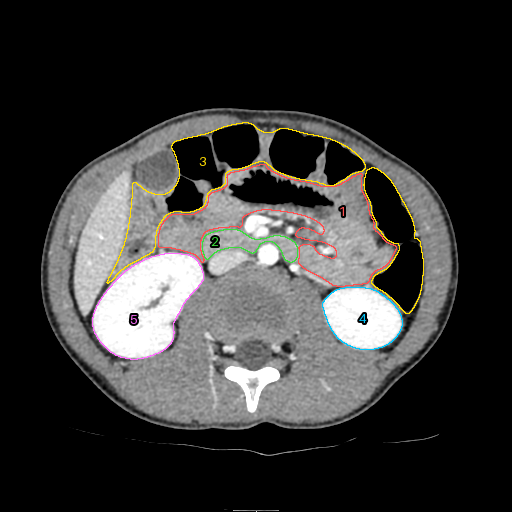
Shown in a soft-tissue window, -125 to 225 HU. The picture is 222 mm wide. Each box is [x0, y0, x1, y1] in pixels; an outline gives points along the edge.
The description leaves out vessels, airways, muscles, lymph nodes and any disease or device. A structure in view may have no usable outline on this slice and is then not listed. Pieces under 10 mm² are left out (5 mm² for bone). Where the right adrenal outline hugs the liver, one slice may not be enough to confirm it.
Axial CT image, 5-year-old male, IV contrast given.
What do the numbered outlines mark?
1: small bowel
2: duodenum
3: large bowel
4: left kidney
5: right kidney
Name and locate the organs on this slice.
| Label | Position |
|---|---|
| Liver | outline 127,171 130,172 129,201 123,240 91,308 83,315 78,307 74,289 74,268 80,239 101,196 122,173; area 8.3 cm² |
| Right kidney | outline 164,253 194,257 201,266 203,280 183,304 173,323 173,339 165,349 137,359 115,355 94,333 92,317 96,305 125,270 146,258; area 14.9 cm² |
| Large bowel | outline 242,122 251,123 264,132 288,128 330,138 354,151 363,160 365,168 334,185 285,175 263,161 232,169 225,174 225,183 207,194 202,207 190,212 167,214 157,228 153,251 126,266 107,283 126,237 132,183 136,182 155,194 168,192 179,177 171,148 174,141; outline 371,167 383,172 395,186 412,218 414,237 420,241 423,258 422,284 419,297 409,313 405,313 390,297 371,283 373,276 390,264 399,249 397,243 387,240 376,227 363,185 366,170; area 31.4 cm² |
| Gallbladder | [136, 148, 177, 192]; area 2.8 cm² |
| Small bowel | outline 259,164 265,164 287,178 321,186 335,186 361,173 361,189 373,227 387,242 396,246 389,262 376,270 367,283 332,285 298,263 298,247 302,244 310,244 320,254 331,258 336,255 335,249 324,242 295,235 301,227 321,234 323,227 304,215 270,209 245,215 240,227 206,231 200,241 203,262 192,253 158,246 160,226 169,215 193,214 201,210 207,204 208,195 227,184 227,174; area 24.3 cm² |
| Duodenum | outline 223,229 237,229 255,239 273,235 285,236 295,242 297,246 297,257 294,261 289,262 284,259 281,251 273,242 265,241 261,243 253,253 240,247 229,247 218,250 206,259 202,251 202,241 204,236 210,232; area 3.1 cm² |
| Vertebral canal | [237, 341, 270, 369] |
| Left kidney | outline 344,287 371,288 395,305 401,315 402,326 391,342 374,349 359,349 347,345 336,337 327,322 322,302 331,292; area 7.3 cm² |
| Bone | outline 231,365 241,367 250,371 256,371 269,366 275,368 279,373 279,377 275,381 270,382 263,387 260,392 256,408 252,412 249,411 247,408 245,394 241,386 237,382 228,379 224,374 225,369 |
| Body surface (skin) | outline 205,109 298,112 337,122 412,167 433,187 445,206 457,249 457,284 448,319 427,353 373,405 347,421 316,429 262,425 230,430 183,430 157,425 129,413 106,396 67,354 49,323 41,291 42,252 52,214 69,182 89,162 144,130 176,116 |